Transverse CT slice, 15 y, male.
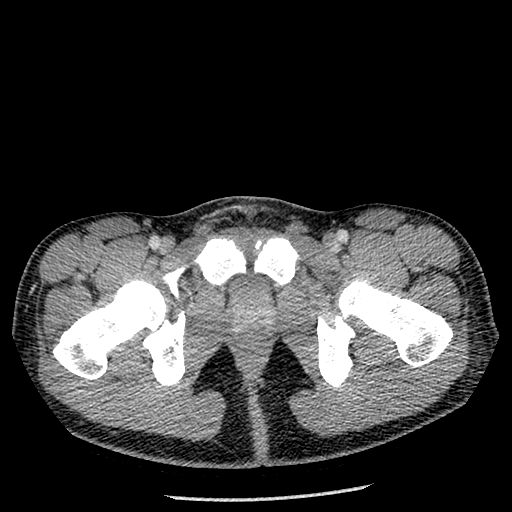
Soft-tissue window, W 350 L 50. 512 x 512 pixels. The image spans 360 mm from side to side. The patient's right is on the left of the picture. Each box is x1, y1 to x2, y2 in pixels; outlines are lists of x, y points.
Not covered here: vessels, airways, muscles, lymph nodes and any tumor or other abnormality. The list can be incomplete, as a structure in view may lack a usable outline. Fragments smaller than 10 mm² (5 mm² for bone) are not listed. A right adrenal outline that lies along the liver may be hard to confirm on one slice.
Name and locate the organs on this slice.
| Organ or tissue | Where |
|---|---|
| Urinary bladder | x1=232 y1=274 x2=267 y2=288 |
| Rectum | x1=237 y1=332 x2=265 y2=364 |
| Prostate | x1=231 y1=293 x2=275 y2=329 |
| Right proximal femur | outline [136, 281, 147, 283, 160, 293, 164, 303, 164, 316, 160, 325, 155, 330, 142, 327, 107, 349, 104, 352, 107, 362, 105, 371, 95, 379, 66, 368, 54, 354, 54, 348, 62, 335, 82, 316, 107, 307, 120, 288] |
| Left proximal femur | outline [353, 282, 362, 282, 380, 293, 409, 300, 441, 316, 452, 332, 449, 341, 430, 361, 420, 365, 408, 363, 401, 357, 398, 344, 393, 338, 372, 328, 356, 313, 344, 315, 341, 312, 340, 296] |
| Other bones | x1=143 y1=314 x2=185 y2=385; outline [179, 268, 181, 268, 182, 271, 176, 280, 177, 292, 173, 293, 166, 280, 166, 276, 167, 274]; x1=198 y1=238 x2=245 y2=284; x1=254 y1=238 x2=295 y2=284; x1=317 y1=316 x2=353 y2=387 |
| Outer skin contour | outline [228, 196, 264, 196, 316, 210, 393, 204, 429, 212, 452, 225, 479, 261, 497, 329, 489, 359, 467, 399, 442, 418, 390, 443, 347, 457, 289, 467, 239, 471, 174, 467, 114, 453, 72, 433, 39, 391, 14, 338, 14, 303, 30, 255, 49, 233, 73, 220, 110, 212, 164, 216] |